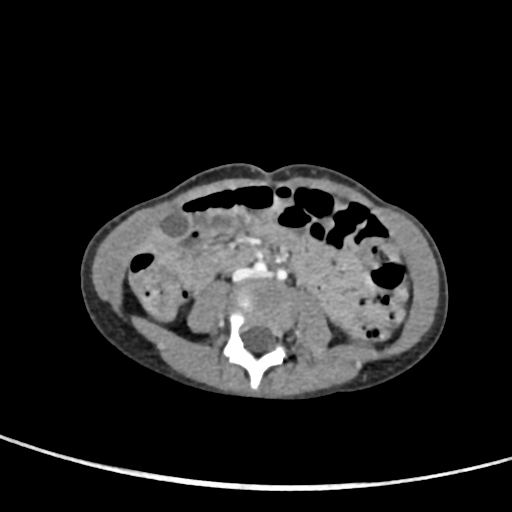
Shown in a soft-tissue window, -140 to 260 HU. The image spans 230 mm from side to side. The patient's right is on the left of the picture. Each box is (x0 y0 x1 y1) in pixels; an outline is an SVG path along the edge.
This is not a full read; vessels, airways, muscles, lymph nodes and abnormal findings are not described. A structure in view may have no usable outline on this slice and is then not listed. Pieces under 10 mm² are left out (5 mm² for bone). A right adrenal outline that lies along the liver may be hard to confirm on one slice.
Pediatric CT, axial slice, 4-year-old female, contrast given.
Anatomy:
| Structure | Location |
|---|---|
| Large intestine | outline M144 251L151 252L158 257L189 293L187 301L170 321L160 322L153 318L130 287L128 265L134 255Z; outline M301 184L327 190L369 207L385 222L393 235V241L387 243L382 240H371L353 249L341 251L312 238L308 232L313 218L293 200L294 189Z; (351 322 393 342) |
| Small intestine | outline M255 183H277L289 187L291 201L311 219L306 229L311 240L341 253L357 250L370 242L392 246L402 257L406 268L409 295L403 322L393 325L383 320H367L350 327L333 323L317 298L297 278L290 265V250L265 239L255 238L250 242L255 255L253 262L216 276L198 294L155 252L141 246L157 222L177 205L222 188Z |
| Bones | outline M233 314H240L243 317V322L238 328V335L243 344V348L255 360H259L278 347H280L284 353L280 363L270 365L263 371L259 383L255 388L251 386V378L248 370L238 363L231 362L229 357L224 353V349L231 335V316Z |
| Skin surface | outline M227 164H246L263 169L302 164L320 166L351 178L379 198L415 217L433 239L447 281L445 321L430 350L404 372L366 389L310 399L270 400L227 396L189 387L140 365L115 348L94 325L82 296L81 265L90 241L107 222L125 210L196 174Z |